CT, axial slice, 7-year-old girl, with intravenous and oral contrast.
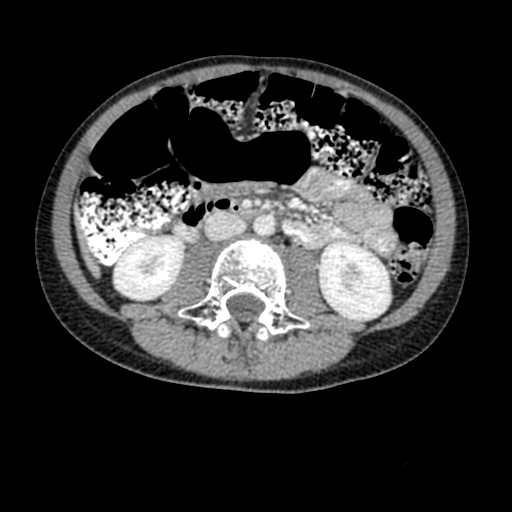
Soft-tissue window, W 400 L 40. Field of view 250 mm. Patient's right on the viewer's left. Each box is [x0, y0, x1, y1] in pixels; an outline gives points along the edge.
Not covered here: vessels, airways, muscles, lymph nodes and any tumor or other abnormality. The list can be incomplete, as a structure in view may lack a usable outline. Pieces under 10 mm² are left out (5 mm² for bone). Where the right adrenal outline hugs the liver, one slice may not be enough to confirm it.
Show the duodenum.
Outline 210,195 225,195 247,204 255,209 255,216 253,219 249,219 227,209 216,208 205,217 196,238 190,241 185,240 176,231 176,224 181,214 198,198.
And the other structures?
- Liver: outline 75,201 85,242 92,257 100,268 100,274 98,277 95,277 89,270 78,242 74,224
- Small intestine: outline 314,166 365,187 388,206 396,237 395,248 388,259 358,240 335,239 309,247 296,234 282,229 280,222 286,202
- Large intestine: outline 248,69 296,76 361,98 385,114 412,143 431,184 436,230 432,247 409,286 401,287 392,273 399,236 391,205 360,181 317,163 313,163 292,184 259,180 203,181 175,218 127,244 111,265 95,260 76,198 80,182 90,170 90,154 103,134 129,108 163,88
- Right kidney: outline 166,234 177,236 183,245 183,256 175,277 163,291 147,300 139,300 126,295 120,290 114,278 114,267 119,256 126,249 147,237
- Left kidney: outline 338,243 354,243 364,247 377,258 391,278 389,303 370,319 341,313 332,308 324,297 319,276 322,253 326,247
- Skeleton: outline 241,242 267,245 276,253 285,281 284,304 288,312 304,318 309,324 307,327 291,327 274,334 268,330 267,337 261,339 258,334 266,326 259,317 265,309 265,303 251,292 238,292 226,300 225,306 230,316 221,322 228,330 225,336 219,334 217,327 210,329 200,324 196,316 182,315 183,309 198,308 204,303 212,285 212,270 221,252 232,243
- Outer skin contour: outline 222,55 300,58 345,70 403,101 426,123 443,146 461,183 467,207 467,268 451,317 437,338 412,360 381,375 303,393 257,393 196,387 147,377 104,359 73,337 53,313 37,272 35,227 44,186 63,147 98,106 129,84 182,62